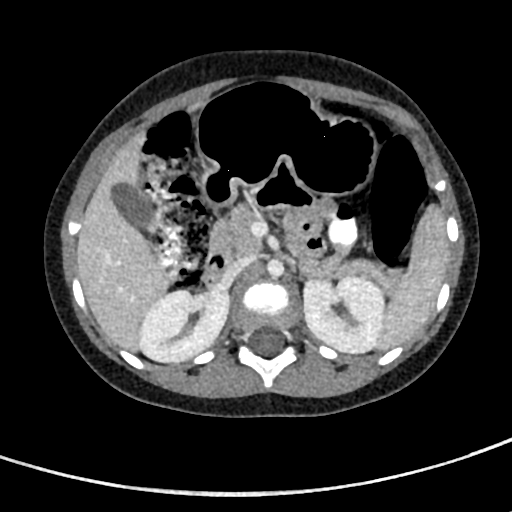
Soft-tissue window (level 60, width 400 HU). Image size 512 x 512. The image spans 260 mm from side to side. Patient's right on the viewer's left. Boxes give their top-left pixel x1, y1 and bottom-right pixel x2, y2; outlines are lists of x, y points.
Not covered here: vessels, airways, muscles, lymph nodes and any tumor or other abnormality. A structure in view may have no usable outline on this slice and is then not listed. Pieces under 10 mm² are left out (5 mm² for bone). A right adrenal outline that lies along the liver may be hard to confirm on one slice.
Axial CT, girl, 5 years old, with contrast.
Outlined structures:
- Liver: outline [140, 131, 136, 176, 114, 180, 107, 189, 107, 197, 117, 215, 137, 234, 164, 272, 167, 285, 146, 309, 137, 329, 137, 348, 130, 351, 105, 332, 88, 303, 78, 269, 78, 242, 84, 216, 104, 172, 123, 144]; x1=189 y1=101 x2=199 y2=109
- Gallbladder: x1=109 y1=182 x2=156 y2=231
- Right kidney: outline [178, 290, 186, 290, 191, 295, 226, 290, 230, 300, 229, 309, 219, 335, 209, 347, 191, 359, 161, 363, 147, 357, 140, 350, 138, 335, 152, 306, 164, 295]
- Large intestine: outline [175, 109, 186, 110, 191, 117, 191, 173, 211, 223, 197, 288, 174, 285, 145, 237, 159, 210, 155, 198, 139, 180, 144, 134, 149, 126]; outline [327, 102, 348, 104, 375, 114, 406, 134, 417, 150, 429, 195, 415, 222, 408, 259, 400, 271, 382, 267, 368, 242, 367, 195, 378, 154, 378, 137, 365, 118, 328, 111, 324, 108]
- Stomach: outline [256, 79, 296, 86, 307, 93, 321, 111, 358, 118, 369, 126, 375, 138, 376, 153, 369, 178, 359, 191, 341, 196, 315, 193, 302, 185, 288, 163, 281, 159, 263, 182, 252, 187, 238, 185, 236, 199, 231, 204, 216, 206, 207, 199, 202, 177, 212, 165, 197, 147, 196, 121, 200, 108, 212, 95]
- Duodenum: x1=203 y1=248 x2=234 y2=284
- Pancreas: x1=210 y1=204 x2=261 y2=257; outline [360, 258, 369, 260, 379, 270, 387, 274, 398, 276, 401, 278, 399, 285, 391, 297, 388, 297, 382, 287, 375, 280, 361, 273, 350, 272, 335, 279, 336, 272, 344, 263]
- Spinal canal: x1=248 y1=326 x2=285 y2=357
- Small intestine: outline [284, 162, 304, 190, 320, 198, 341, 200, 353, 212, 357, 240, 330, 274, 303, 274, 284, 240, 282, 212, 262, 212, 252, 201, 250, 192, 269, 181]
- Left kidney: outline [349, 275, 369, 279, 381, 289, 385, 298, 385, 322, 381, 340, 373, 349, 361, 353, 347, 353, 328, 345, 312, 333, 304, 315, 304, 286, 309, 280, 325, 278, 337, 283]
- Spleen: outline [432, 204, 439, 205, 445, 215, 447, 257, 441, 287, 421, 331, 405, 344, 378, 351, 385, 332, 388, 307, 408, 270, 418, 224]
- Bones: x1=69 y1=223 x2=78 y2=232; x1=73 y1=283 x2=83 y2=303; x1=123 y1=353 x2=140 y2=367; x1=197 y1=352 x2=211 y2=363; outline [243, 348, 247, 349, 256, 356, 265, 360, 271, 360, 284, 351, 290, 349, 293, 352, 294, 358, 274, 377, 271, 383, 268, 385, 264, 382, 264, 380, 257, 371, 249, 365, 242, 362, 240, 359, 240, 351]; x1=244 y1=284 x2=287 y2=313; x1=321 y1=347 x2=334 y2=357; x1=381 y1=349 x2=399 y2=363; x1=438 y1=286 x2=449 y2=306; x1=448 y1=220 x2=457 y2=239
- Skin surface: outline [225, 50, 319, 52, 355, 62, 383, 76, 421, 109, 467, 182, 479, 231, 479, 260, 471, 299, 457, 330, 434, 363, 413, 382, 387, 397, 337, 413, 308, 417, 229, 418, 167, 409, 134, 399, 104, 381, 81, 357, 56, 315, 44, 271, 44, 227, 52, 196, 70, 162, 103, 117, 143, 81, 188, 58]